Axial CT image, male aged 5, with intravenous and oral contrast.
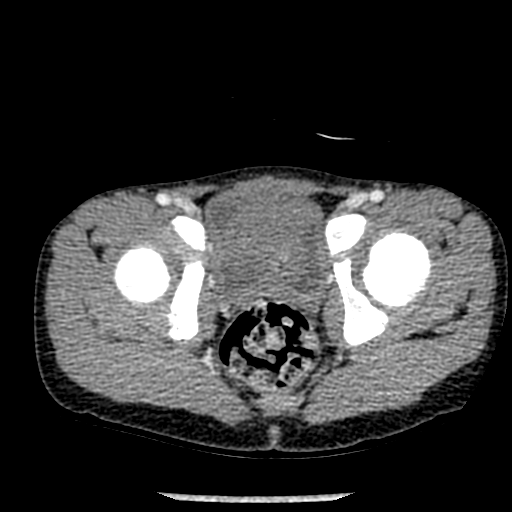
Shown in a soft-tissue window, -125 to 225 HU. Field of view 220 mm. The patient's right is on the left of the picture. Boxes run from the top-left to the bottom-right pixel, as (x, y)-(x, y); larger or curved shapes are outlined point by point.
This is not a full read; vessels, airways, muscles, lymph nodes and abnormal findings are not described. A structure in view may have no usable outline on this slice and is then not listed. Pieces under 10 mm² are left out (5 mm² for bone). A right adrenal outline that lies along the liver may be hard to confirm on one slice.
Anatomy:
The large intestine is at outline (257, 193) (302, 196) (316, 202) (308, 206) (301, 217) (293, 262) (279, 277) (280, 297) (257, 293) (261, 266) (252, 257) (230, 256) (210, 269) (206, 263) (208, 235) (223, 237) (231, 233) (244, 208) (242, 198). The urinary bladder is at outline (223, 193) (236, 194) (241, 200) (242, 208) (235, 225) (227, 233) (223, 235) (218, 235) (208, 228) (205, 219) (204, 209) (207, 202) (211, 198); outline (235, 258) (247, 259) (255, 262) (258, 267) (258, 279) (251, 290) (243, 296) (235, 298) (223, 297) (219, 295) (213, 288) (212, 280) (216, 269) (222, 262); outline (310, 208) (315, 209) (319, 215) (325, 245) (326, 268) (323, 288) (319, 297) (310, 305) (302, 305) (288, 298) (283, 293) (280, 285) (284, 276) (295, 265) (304, 216). Rectum at outline (259, 298) (283, 300) (296, 306) (309, 319) (320, 340) (322, 354) (319, 360) (303, 381) (290, 391) (256, 391) (228, 375) (218, 363) (215, 346) (222, 328) (239, 307). The right femoral head is at outline (139, 248) (151, 250) (158, 255) (167, 274) (167, 285) (165, 289) (157, 296) (140, 302) (134, 301) (120, 289) (115, 275) (123, 257) (127, 253). Left femoral head: outline (393, 233) (407, 234) (421, 242) (427, 251) (430, 263) (430, 274) (421, 291) (412, 301) (400, 306) (384, 303) (374, 297) (366, 287) (363, 277) (372, 246). The other bones are at outline (197, 261) (201, 262) (204, 272) (196, 306) (198, 323) (197, 332) (188, 339) (174, 339) (169, 334) (173, 326) (168, 315) (172, 313) (170, 305) (182, 280) (184, 268); outline (177, 216) (185, 216) (195, 220) (202, 226) (204, 230) (204, 248) (202, 250) (198, 248) (193, 248) (186, 243) (176, 231) (172, 221); outline (350, 214) (359, 215) (364, 218) (366, 221) (363, 232) (359, 239) (352, 246) (345, 250) (341, 250) (332, 254) (328, 247) (327, 237) (325, 233) (328, 222) (335, 217); outline (346, 259) (350, 261) (352, 286) (372, 306) (382, 311) (387, 317) (383, 331) (355, 345) (349, 343) (344, 337) (345, 309) (343, 298) (334, 276) (334, 263) (342, 262). Outer skin contour: outline (263, 165) (297, 166) (356, 178) (431, 184) (468, 200) (493, 221) (510, 250) (510, 303) (488, 361) (467, 398) (449, 413) (407, 431) (350, 447) (309, 453) (207, 447) (76, 413) (59, 404) (40, 376) (33, 323) (36, 269) (42, 247) (52, 229) (78, 205) (108, 190).